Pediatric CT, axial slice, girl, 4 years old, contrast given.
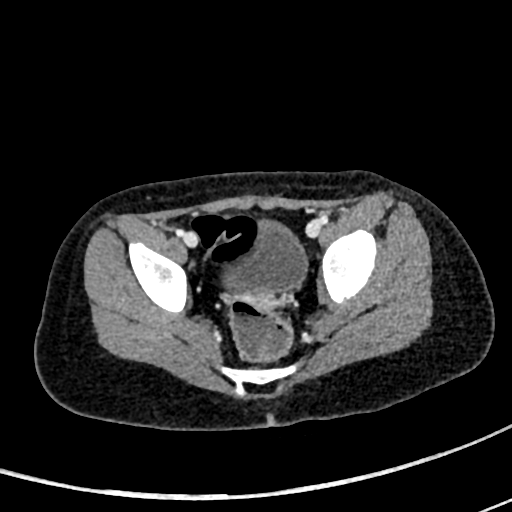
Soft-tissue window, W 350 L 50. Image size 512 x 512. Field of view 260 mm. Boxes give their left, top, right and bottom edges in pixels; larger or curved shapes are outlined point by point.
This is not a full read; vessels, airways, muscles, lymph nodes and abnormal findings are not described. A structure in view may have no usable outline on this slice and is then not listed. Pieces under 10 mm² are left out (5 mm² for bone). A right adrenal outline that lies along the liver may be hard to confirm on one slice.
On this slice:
Large intestine at outline (207, 213) (218, 213) (224, 218) (237, 214) (245, 214) (252, 217) (257, 226) (257, 234) (251, 248) (228, 263) (221, 265) (213, 264) (210, 261) (211, 253) (201, 246) (198, 235) (188, 225) (192, 218). The urinary bladder is at outline (259, 219) (270, 219) (282, 224) (301, 243) (306, 255) (307, 270) (299, 289) (235, 295) (225, 288) (224, 273) (232, 263) (253, 247) (259, 234) (257, 221). Rectum: outline (234, 300) (241, 300) (263, 308) (290, 324) (293, 329) (293, 342) (286, 356) (277, 361) (265, 363) (245, 361) (238, 356) (229, 324) (231, 304). Uterus and cervix at outline (263, 294) (271, 294) (277, 300) (283, 294) (285, 294) (285, 305) (283, 307) (277, 306) (273, 309) (267, 309) (243, 299) (233, 299) (231, 297) (253, 296). Skeleton at outline (132, 243) (143, 244) (152, 251) (171, 260) (183, 270) (186, 278) (186, 298) (181, 310) (172, 312) (164, 309) (145, 292) (130, 260) (129, 247); outline (291, 366) (295, 368) (291, 373) (263, 383) (244, 380) (242, 381) (240, 383) (243, 390) (242, 393) (239, 393) (236, 390) (237, 383) (222, 370) (223, 368) (228, 368) (231, 370) (261, 371) (272, 369) (284, 369); outline (357, 230) (363, 230) (373, 237) (376, 251) (374, 265) (361, 288) (352, 296) (344, 297) (340, 302) (337, 302) (331, 297) (326, 287) (322, 267) (323, 258) (328, 248) (336, 240). Outer skin contour: outline (341, 170) (372, 172) (414, 190) (442, 210) (464, 237) (479, 263) (494, 311) (491, 344) (475, 368) (453, 381) (380, 411) (237, 432) (166, 431) (99, 421) (69, 411) (47, 393) (34, 362) (34, 341) (46, 286) (60, 245) (73, 225) (94, 204) (133, 186) (192, 176) (243, 171) (324, 173).